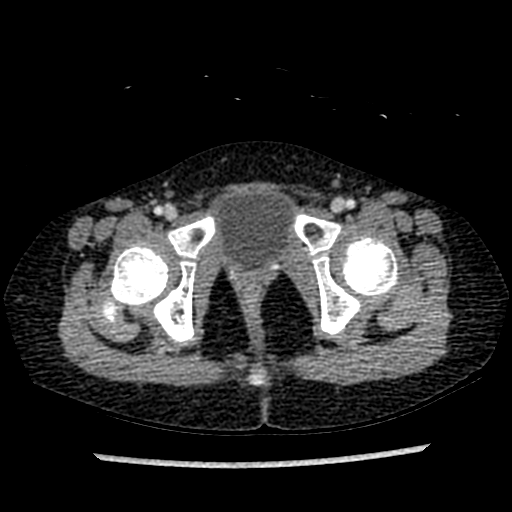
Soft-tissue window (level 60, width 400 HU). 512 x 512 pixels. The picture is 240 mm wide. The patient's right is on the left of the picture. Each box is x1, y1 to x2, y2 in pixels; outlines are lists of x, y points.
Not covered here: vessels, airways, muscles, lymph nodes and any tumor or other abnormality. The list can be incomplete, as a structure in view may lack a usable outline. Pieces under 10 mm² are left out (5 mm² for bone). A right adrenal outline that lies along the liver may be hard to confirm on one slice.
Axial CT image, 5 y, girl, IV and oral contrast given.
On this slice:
- Urinary bladder: outline [243, 192, 276, 194, 292, 210, 287, 235, 280, 248, 266, 262, 247, 267, 234, 265, 226, 260, 217, 242, 217, 216, 221, 201]
- Rectum: x1=240 y1=284 x2=261 y2=341
- Right proximal femur: outline [130, 247, 157, 256, 168, 269, 166, 283, 162, 292, 152, 299, 137, 304, 114, 302, 111, 294, 112, 279, 116, 266, 124, 251]
- Left proximal femur: x1=344 y1=239 x2=397 y2=296
- Other bones: x1=105 y1=308 x2=116 y2=321; outline [183, 261, 194, 262, 195, 269, 193, 272, 194, 279, 191, 292, 191, 322, 193, 335, 191, 339, 181, 342, 173, 339, 162, 327, 154, 314, 154, 308, 172, 290, 179, 286, 182, 280, 182, 267, 180, 262]; x1=168 y1=217 x2=214 y2=257; x1=295 y1=214 x2=340 y2=255; outline [325, 254, 328, 258, 329, 275, 333, 281, 350, 296, 357, 299, 360, 304, 359, 309, 343, 328, 334, 334, 323, 331, 320, 325, 320, 292, 316, 271, 312, 261]
- Skin surface: outline [255, 140, 285, 142, 314, 150, 427, 196, 460, 214, 484, 242, 509, 291, 497, 338, 483, 365, 453, 387, 405, 411, 358, 425, 307, 433, 272, 429, 232, 432, 177, 429, 109, 413, 41, 386, 22, 358, 3, 300, 12, 272, 37, 234, 64, 212, 156, 174, 194, 154, 223, 144]